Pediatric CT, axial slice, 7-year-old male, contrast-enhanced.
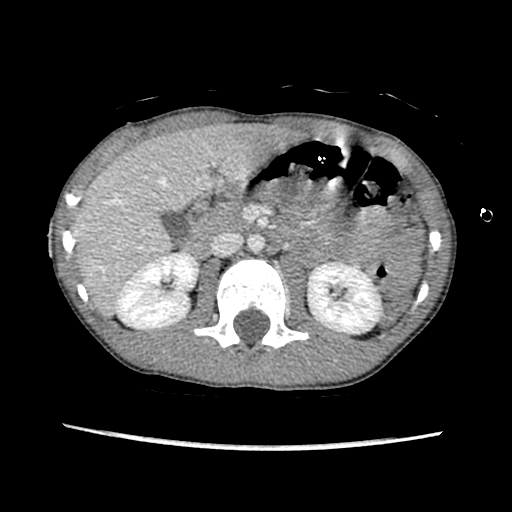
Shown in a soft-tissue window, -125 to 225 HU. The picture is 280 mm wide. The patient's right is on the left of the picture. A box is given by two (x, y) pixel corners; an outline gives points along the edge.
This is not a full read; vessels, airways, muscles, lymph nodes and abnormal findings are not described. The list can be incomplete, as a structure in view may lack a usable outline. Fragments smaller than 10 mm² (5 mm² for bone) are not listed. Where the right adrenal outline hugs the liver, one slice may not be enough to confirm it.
Structures:
- Spinal canal: (234, 310)-(268, 340)
- Liver: outline (218, 124) (274, 125) (301, 130) (307, 135) (271, 155) (227, 187) (205, 195) (196, 211) (162, 211) (157, 221) (171, 246) (139, 265) (125, 278) (113, 299) (111, 313) (107, 315) (90, 293) (76, 253) (75, 221) (84, 194) (107, 165) (134, 146) (163, 134)
- Gallbladder: (161, 213)-(192, 240)
- Stomach: outline (309, 139) (337, 142) (344, 151) (344, 178) (333, 198) (319, 205) (297, 207) (266, 203) (244, 193) (242, 183) (255, 168) (282, 150)
- Pancreas: (208, 201)-(246, 232)
- Duodenum: outline (200, 220) (203, 220) (206, 224) (205, 226) (210, 244) (210, 251) (203, 259) (199, 259) (193, 253) (182, 248) (182, 245) (192, 236) (194, 229); outline (232, 186) (236, 190) (233, 196) (226, 201) (214, 205) (210, 208) (204, 207) (203, 202) (207, 196)
- Small intestine: outline (334, 200) (347, 214) (381, 214) (400, 228) (421, 231) (424, 244) (421, 266) (411, 295) (404, 291) (386, 295) (366, 271) (349, 261) (325, 259) (308, 263) (278, 247) (266, 236) (265, 229) (274, 208) (310, 209)
- Large intestine: outline (350, 143) (371, 148) (397, 166) (417, 201) (421, 227) (413, 229) (402, 227) (381, 211) (352, 213) (344, 208) (342, 196); (381, 291)-(408, 328)
- Right kidney: outline (170, 253) (190, 254) (197, 262) (196, 281) (186, 293) (190, 300) (187, 315) (180, 322) (166, 327) (130, 327) (116, 313) (116, 301) (121, 288) (137, 269)
- Left kidney: outline (330, 261) (343, 262) (357, 268) (374, 284) (382, 301) (383, 312) (373, 328) (363, 333) (342, 333) (326, 327) (313, 315) (307, 295) (309, 278) (318, 265)
- Skeleton: (62, 231)-(74, 251); (66, 194)-(79, 206); (78, 284)-(87, 300); outline (251, 259) (262, 260) (277, 272) (286, 296) (287, 311) (283, 314) (283, 324) (289, 330) (307, 333) (305, 339) (295, 339) (278, 347) (262, 343) (270, 328) (270, 318) (253, 301) (233, 318) (233, 328) (239, 339) (237, 343) (223, 347) (214, 337) (195, 333) (195, 329) (213, 327) (219, 321) (217, 292) (222, 276) (238, 262); (417, 284)-(427, 302); (430, 231)-(440, 250)
- Outer skin contour: outline (197, 105) (249, 113) (314, 112) (353, 120) (401, 140) (423, 160) (438, 180) (453, 217) (457, 238) (455, 265) (447, 294) (421, 332) (372, 376) (341, 389) (278, 391) (204, 387) (140, 373) (108, 353) (71, 309) (54, 274) (47, 241) (50, 218) (66, 180) (86, 154) (116, 128) (170, 110)